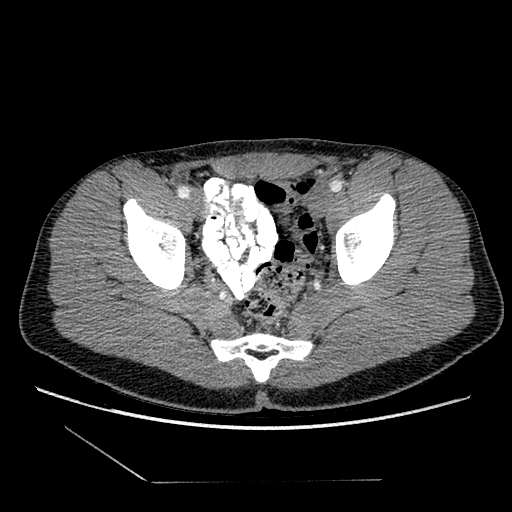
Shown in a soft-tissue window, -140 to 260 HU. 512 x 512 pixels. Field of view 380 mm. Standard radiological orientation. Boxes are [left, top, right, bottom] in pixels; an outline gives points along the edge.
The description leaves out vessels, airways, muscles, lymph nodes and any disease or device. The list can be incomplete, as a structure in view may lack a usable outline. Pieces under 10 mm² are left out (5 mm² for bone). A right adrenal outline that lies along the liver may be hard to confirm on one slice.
CT, axial slice, 15-year-old boy, IV and oral contrast given.
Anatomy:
The small bowel is at outline 213,176 249,184 273,218 277,231 273,252 256,266 253,285 239,299 202,247 201,233 207,211 203,186. Large bowel at outline 309,176 317,176 320,180 307,201 309,211 321,225 319,255 305,289 279,329 274,333 260,331 240,319 239,309 256,283 257,268 272,259 279,231 271,210 257,196 252,184 258,179. Bone: outline 130,199 135,200 149,216 169,223 183,236 185,241 184,271 183,278 177,287 164,289 154,284 132,257 127,240 128,226 124,214 124,205; outline 253,334 266,334 286,340 302,340 310,343 311,348 301,359 282,358 270,370 268,377 264,381 259,381 242,358 236,357 221,361 211,345 213,340 229,341 with a hole 247,347 267,350 274,348 279,352 275,356 259,360 244,352; outline 385,194 388,194 395,203 391,249 380,268 369,279 350,285 342,279 338,271 336,234 346,222 370,210. The body surface (skin) is at outline 270,138 313,138 386,146 406,152 450,178 471,204 501,292 503,315 492,338 432,379 385,399 327,411 260,411 236,417 197,415 139,401 94,383 30,347 19,324 22,293 44,220 71,186 95,168 127,154 220,140.